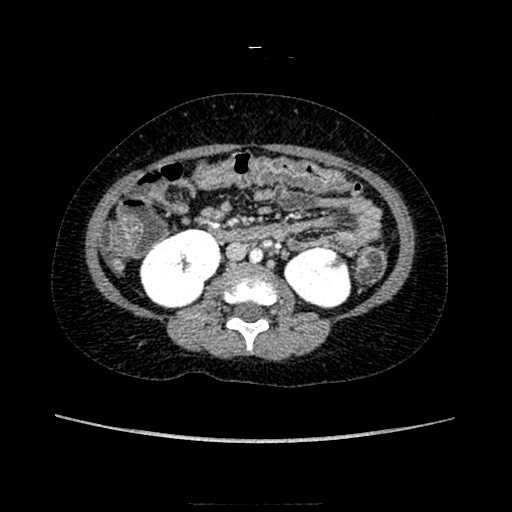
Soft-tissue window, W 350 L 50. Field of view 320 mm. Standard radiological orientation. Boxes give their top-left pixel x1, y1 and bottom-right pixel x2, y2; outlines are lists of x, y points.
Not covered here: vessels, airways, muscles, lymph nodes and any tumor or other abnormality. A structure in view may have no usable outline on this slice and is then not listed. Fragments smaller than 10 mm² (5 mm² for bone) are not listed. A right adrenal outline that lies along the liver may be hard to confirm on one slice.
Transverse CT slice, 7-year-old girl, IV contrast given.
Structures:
The large intestine is at outline [128, 197, 147, 203, 164, 221, 167, 230, 142, 257, 129, 260, 123, 271, 117, 274, 103, 258, 99, 242, 100, 229, 104, 223, 112, 220, 117, 202]; outline [237, 151, 247, 151, 254, 156, 267, 158, 283, 156, 307, 160, 320, 167, 335, 168, 348, 178, 360, 182, 362, 190, 350, 195, 347, 191, 337, 194, 310, 192, 282, 183, 241, 187, 232, 185, 213, 189, 200, 189, 194, 184, 192, 172, 199, 160, 211, 163]; x1=354 y1=246 x2=386 y2=285. Small intestine: outline [176, 161, 183, 162, 183, 177, 193, 185, 196, 194, 194, 197, 190, 197, 186, 187, 175, 187, 170, 184, 164, 197, 169, 200, 184, 201, 188, 206, 186, 213, 175, 215, 156, 201, 139, 195, 124, 194, 125, 190, 141, 175, 154, 168]; x1=202 y1=202 x2=232 y2=221; outline [277, 185, 323, 198, 363, 197, 382, 209, 381, 236, 357, 246, 349, 256, 325, 245, 293, 251, 285, 241, 273, 236, 226, 242, 208, 230, 210, 227, 232, 230, 278, 222, 292, 224, 328, 214, 335, 215, 336, 225, 297, 231, 289, 235, 295, 240, 304, 241, 355, 228, 354, 218, 344, 209, 286, 211, 271, 200, 257, 201, 253, 198, 256, 190, 270, 189]; x1=258 y1=206 x2=271 y2=214. The right kidney is at outline [192, 229, 207, 232, 216, 241, 219, 249, 217, 267, 203, 281, 200, 294, 192, 301, 173, 307, 157, 303, 143, 286, 140, 274, 142, 263, 159, 243]. The spinal canal is at x1=235 y1=302 x2=262 y2=321. The left kidney is at outline [317, 247, 324, 247, 338, 254, 347, 268, 349, 293, 338, 305, 321, 306, 302, 298, 284, 276, 286, 265, 294, 257]. Bones at outline [244, 282, 249, 289, 254, 288, 256, 285, 261, 285, 263, 283, 266, 287, 270, 289, 269, 292, 273, 293, 275, 296, 275, 300, 269, 305, 259, 303, 256, 300, 249, 298, 241, 301, 236, 300, 234, 302, 227, 301, 225, 298, 225, 293, 226, 292, 232, 296, 236, 296, 238, 285]; outline [232, 318, 239, 318, 246, 323, 254, 323, 260, 319, 263, 319, 266, 321, 268, 327, 267, 329, 260, 331, 256, 334, 252, 342, 252, 348, 249, 350, 247, 348, 246, 341, 242, 333, 237, 329, 230, 329, 226, 325]. Skin surface: outline [229, 92, 281, 94, 333, 108, 386, 144, 425, 187, 445, 233, 447, 295, 439, 321, 429, 338, 400, 364, 364, 379, 295, 388, 234, 383, 200, 374, 147, 381, 127, 377, 98, 364, 81, 352, 64, 333, 52, 302, 51, 268, 58, 230, 78, 187, 117, 144, 147, 121, 183, 102].